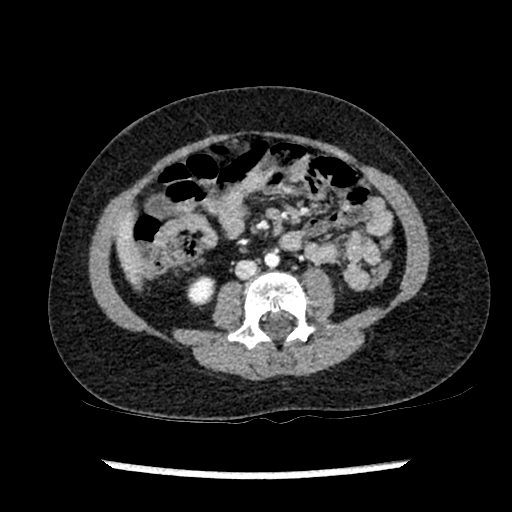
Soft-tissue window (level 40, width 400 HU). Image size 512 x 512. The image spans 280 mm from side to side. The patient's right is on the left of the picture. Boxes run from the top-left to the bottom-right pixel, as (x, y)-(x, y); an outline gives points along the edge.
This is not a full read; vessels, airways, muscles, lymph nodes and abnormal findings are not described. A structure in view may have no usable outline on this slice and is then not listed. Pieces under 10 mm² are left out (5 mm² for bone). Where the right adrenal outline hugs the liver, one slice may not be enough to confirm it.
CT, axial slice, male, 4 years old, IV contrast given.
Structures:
[{"structure": "liver", "location": ["outline (130, 209) (134, 209) (136, 211) (135, 217) (129, 231) (129, 244) (142, 280) (141, 289) (139, 290) (134, 288) (130, 284) (124, 274) (116, 248) (116, 235) (118, 229) (123, 218)"]},
{"structure": "gallbladder", "location": ["(144, 195)-(171, 218)"]},
{"structure": "small bowel", "location": ["outline (275, 141) (294, 142) (349, 162) (392, 212) (395, 218) (393, 244) (383, 253) (382, 259) (369, 268) (369, 278) (362, 290) (346, 284) (337, 264) (312, 262) (299, 250) (283, 250) (277, 244) (283, 233) (333, 210) (338, 200) (331, 193) (313, 201) (264, 192) (252, 193) (243, 201) (251, 215) (243, 232) (232, 240) (224, 236) (217, 217) (209, 212) (206, 216) (218, 237) (210, 250) (206, 250) (202, 240) (193, 233) (168, 230) (166, 220) (173, 207) (155, 182) (164, 166) (197, 151) (227, 159) (246, 151) (266, 150)"]},
{"structure": "large bowel", "location": ["outline (142, 211) (161, 220) (165, 230) (170, 235) (187, 234) (199, 239) (202, 244) (200, 256) (159, 277) (150, 280) (144, 279) (138, 268) (130, 241) (132, 226)", "(205, 138)-(269, 157)", "outline (387, 260) (391, 262) (391, 268) (384, 280) (370, 291) (367, 289) (367, 286) (371, 281) (370, 270) (374, 266)"]},
{"structure": "right kidney", "location": ["(187, 277)-(214, 305)"]},
{"structure": "bone", "location": ["outline (274, 272) (290, 276) (301, 288) (306, 299) (304, 320) (313, 330) (304, 341) (299, 338) (287, 341) (287, 337) (298, 326) (299, 319) (285, 309) (278, 311) (270, 309) (263, 313) (258, 320) (259, 329) (269, 340) (260, 341) (249, 348) (240, 341) (228, 339) (230, 334) (244, 324) (246, 318) (244, 306) (247, 290) (251, 283) (260, 276)"]},
{"structure": "body surface (skin)", "location": ["outline (250, 86) (313, 90) (365, 110) (415, 155) (471, 228) (483, 253) (489, 277) (487, 320) (467, 360) (427, 393) (401, 403) (356, 411) (286, 411) (225, 422) (173, 421) (126, 413) (104, 403) (74, 378) (61, 359) (50, 330) (50, 278) (64, 216) (86, 169) (120, 131) (149, 112) (189, 96)"]}]